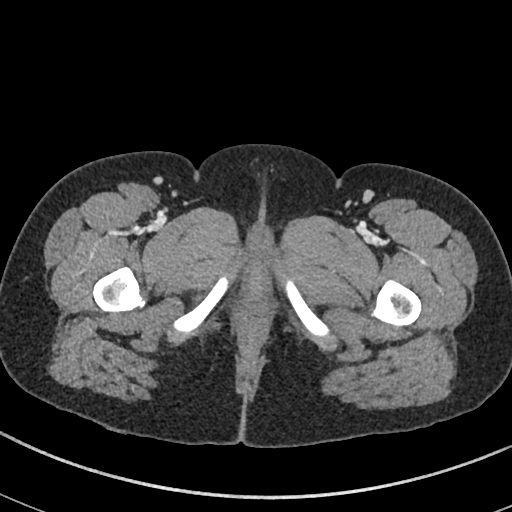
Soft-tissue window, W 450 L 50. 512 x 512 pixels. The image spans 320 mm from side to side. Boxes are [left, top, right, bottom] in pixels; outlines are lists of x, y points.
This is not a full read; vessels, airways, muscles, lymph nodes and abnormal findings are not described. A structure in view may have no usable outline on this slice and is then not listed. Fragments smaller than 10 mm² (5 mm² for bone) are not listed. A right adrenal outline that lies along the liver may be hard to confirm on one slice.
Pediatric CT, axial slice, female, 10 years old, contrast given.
Anatomy:
Right proximal femur at outline 123,267 128,267 131,270 139,287 139,294 144,301 143,306 132,309 106,311 102,309 94,299 94,285 104,276. Left proximal femur: outline 388,280 393,280 401,284 418,297 421,303 421,310 418,317 412,323 406,325 393,324 383,321 371,314 376,307 378,293. Other bones at outline 223,277 227,281 226,288 223,294 202,321 196,327 188,332 178,330 174,326 175,321 198,306 217,282; outline 288,281 292,282 306,305 315,316 326,326 328,330 326,334 316,335 305,326 297,314 288,296 286,289. Skin surface at outline 242,144 295,148 338,172 366,163 402,166 433,176 464,194 486,218 510,262 510,376 477,408 427,427 307,447 276,448 177,445 125,435 54,409 18,385 1,366 0,360 1,269 40,199 71,171 108,156 155,150 199,162 220,150.